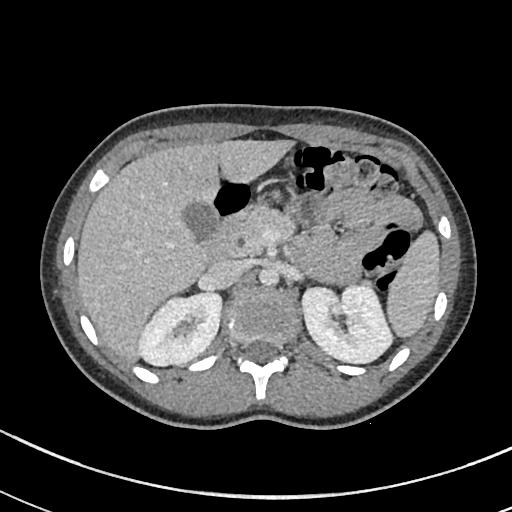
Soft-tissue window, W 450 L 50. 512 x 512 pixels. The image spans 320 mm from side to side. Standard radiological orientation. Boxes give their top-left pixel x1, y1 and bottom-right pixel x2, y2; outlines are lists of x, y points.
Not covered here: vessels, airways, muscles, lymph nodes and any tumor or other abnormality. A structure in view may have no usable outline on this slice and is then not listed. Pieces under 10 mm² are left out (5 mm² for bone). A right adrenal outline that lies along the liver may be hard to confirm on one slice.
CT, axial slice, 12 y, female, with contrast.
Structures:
Liver: outline [280, 139, 296, 142, 256, 178, 247, 183, 233, 183, 224, 178, 219, 166, 216, 196, 211, 200, 193, 199, 178, 209, 179, 222, 201, 249, 207, 266, 195, 283, 168, 295, 152, 309, 139, 331, 138, 360, 133, 364, 124, 362, 98, 332, 79, 285, 80, 235, 86, 214, 95, 199, 121, 169, 153, 152, 224, 141]; about 83.8 cm² on this slice
Right kidney: outline [201, 292, 217, 293, 222, 299, 219, 327, 208, 347, 181, 365, 155, 366, 146, 362, 140, 354, 140, 340, 150, 317, 171, 298, 190, 297]; about 18.0 cm² on this slice
Gallbladder: x1=179 y1=200 x2=219 y2=243; about 5.0 cm² on this slice
Duodenum: outline [252, 205, 256, 208, 256, 210, 248, 215, 238, 225, 230, 236, 228, 244, 229, 256, 213, 262, 209, 262, 202, 247, 214, 237, 220, 227, 222, 220, 224, 218, 241, 212]; about 4.2 cm² on this slice
Large intestine: x1=213 y1=182 x2=251 y2=217; outline [308, 144, 382, 158, 399, 173, 400, 183, 397, 192, 390, 197, 378, 198, 367, 190, 356, 188, 332, 191, 297, 189, 294, 185, 292, 154, 298, 147]; outline [389, 223, 395, 223, 409, 232, 412, 235, 412, 240, 387, 292, 383, 294, 362, 271, 360, 261, 365, 253, 375, 247, 384, 238, 387, 232, 385, 227]; about 28.4 cm² on this slice
Pancreas: outline [263, 209, 274, 209, 289, 216, 297, 227, 296, 232, 289, 239, 283, 240, 275, 229, 267, 228, 261, 233, 261, 237, 267, 242, 266, 250, 262, 255, 251, 257, 237, 257, 233, 255, 230, 252, 230, 243, 233, 234, 249, 216]; about 7.7 cm² on this slice
Spinal canal: x1=247 y1=340 x2=274 y2=362
Stomach: x1=271 y1=188 x2=283 y2=201
Small intestine: outline [341, 190, 365, 191, 377, 200, 400, 194, 417, 204, 423, 222, 414, 232, 396, 221, 386, 222, 383, 236, 359, 257, 362, 278, 356, 283, 331, 286, 314, 281, 285, 258, 282, 246, 299, 232, 300, 226, 283, 207, 296, 194]; about 33.5 cm² on this slice
Left kidney: outline [352, 285, 368, 286, 375, 291, 393, 337, 393, 343, 381, 355, 363, 364, 340, 361, 322, 350, 308, 332, 302, 310, 302, 295, 307, 288, 329, 288, 338, 297, 331, 307, 331, 315, 346, 333, 346, 319, 340, 297]; about 20.8 cm² on this slice
Spleen: outline [424, 230, 431, 231, 438, 244, 439, 275, 435, 297, 427, 319, 419, 330, 409, 337, 400, 337, 393, 332, 388, 321, 387, 298, 404, 260]; about 15.1 cm² on this slice
Skeleton: x1=63 y1=237 x2=74 y2=264; outline [82, 316, 85, 316, 92, 325, 97, 338, 96, 344, 91, 341, 84, 331, 80, 320]; x1=90 y1=169 x2=108 y2=191; outline [135, 367, 141, 367, 148, 370, 155, 374, 158, 380, 155, 383, 144, 381, 136, 375, 133, 370]; x1=189 y1=356 x2=216 y2=371; outline [282, 356, 287, 359, 287, 362, 281, 371, 275, 371, 269, 376, 267, 379, 265, 396, 263, 398, 258, 399, 256, 397, 255, 382, 252, 375, 249, 372, 243, 372, 240, 370, 240, 364, 238, 360, 240, 358, 242, 362, 247, 360, 253, 362, 260, 367, 263, 367, 266, 364, 272, 362, 275, 359, 279, 359]; x1=337 y1=365 x2=364 y2=375; x1=389 y1=348 x2=409 y2=370; x1=434 y1=292 x2=446 y2=319; x1=438 y1=217 x2=450 y2=238
Outer skin contour: outline [194, 104, 327, 106, 370, 114, 412, 134, 446, 173, 463, 203, 473, 233, 477, 261, 475, 296, 465, 327, 449, 352, 401, 400, 359, 423, 335, 429, 308, 429, 265, 419, 216, 429, 177, 427, 152, 419, 116, 400, 92, 382, 68, 355, 48, 316, 40, 283, 42, 241, 60, 192, 87, 156, 124, 123, 155, 110]